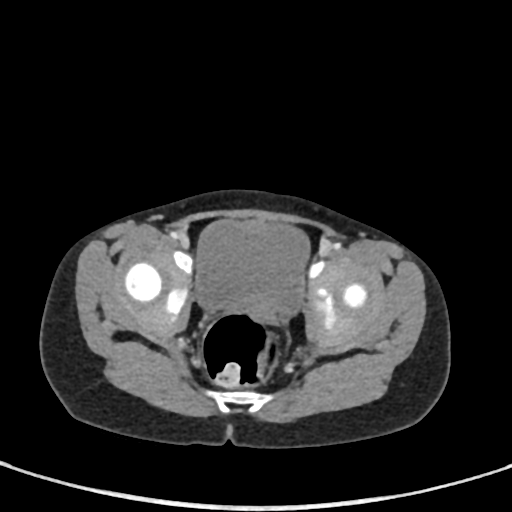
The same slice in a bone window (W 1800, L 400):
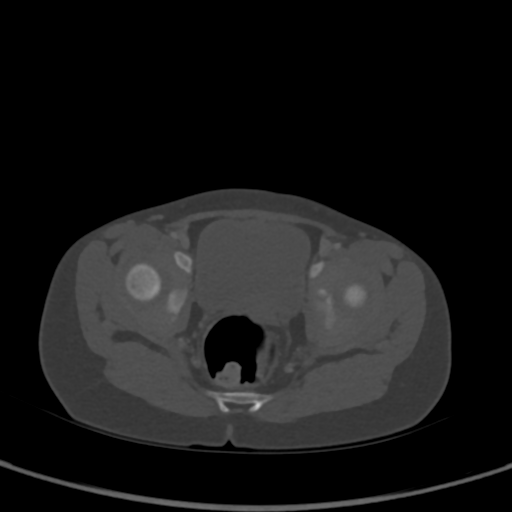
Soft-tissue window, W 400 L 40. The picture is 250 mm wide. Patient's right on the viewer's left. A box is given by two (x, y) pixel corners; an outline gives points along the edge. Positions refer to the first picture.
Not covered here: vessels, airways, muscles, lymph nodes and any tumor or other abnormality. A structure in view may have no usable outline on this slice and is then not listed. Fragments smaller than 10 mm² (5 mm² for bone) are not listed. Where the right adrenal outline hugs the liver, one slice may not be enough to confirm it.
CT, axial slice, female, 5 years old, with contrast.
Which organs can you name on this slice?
Urinary bladder, rectum, uterus and cervix, gonad (ovary), right femoral head and left femoral head.
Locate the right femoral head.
At (126, 264)-(160, 299).
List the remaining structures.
Urinary bladder: outline (224, 220) (286, 224) (306, 235) (309, 256) (298, 309) (255, 294) (242, 295) (230, 306) (217, 310) (208, 310) (199, 303) (196, 297) (198, 238) (206, 226)
Rectum: outline (231, 312) (246, 312) (257, 316) (273, 330) (280, 342) (279, 358) (273, 374) (265, 383) (251, 389) (238, 390) (218, 386) (202, 370) (200, 343) (203, 333) (212, 320)
Uterus and cervix: (237, 296)-(279, 316)
Gonad (ovary): (281, 310)-(290, 322)
Left femoral head: (343, 283)-(366, 306)
Other bones: (167, 291)-(185, 312); (174, 252)-(191, 271); outline (208, 391) (220, 393) (251, 392) (261, 396) (271, 396) (271, 398) (263, 403) (256, 410) (252, 410) (251, 405) (249, 403) (237, 401) (227, 401) (225, 403) (226, 409) (222, 410) (216, 400) (206, 393); (311, 263)-(322, 276); (325, 298)-(332, 323)
Skin surface: outline (234, 189) (275, 192) (311, 200) (384, 232) (410, 249) (429, 267) (441, 287) (447, 307) (450, 364) (441, 395) (420, 420) (400, 431) (351, 443) (298, 449) (253, 449) (207, 446) (197, 442) (186, 445) (158, 442) (106, 430) (76, 420) (69, 414) (46, 378) (39, 348) (44, 305) (64, 255) (81, 238) (118, 218) (196, 194)